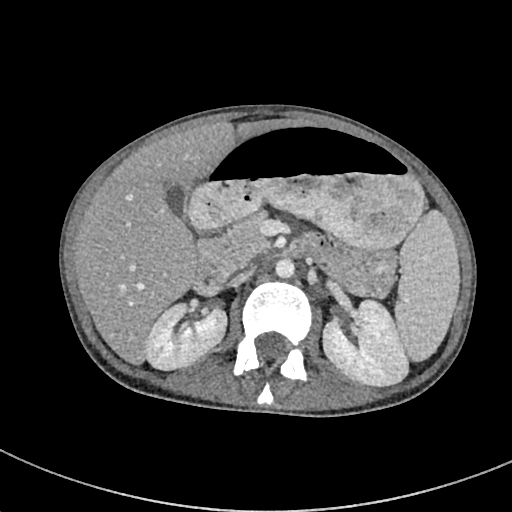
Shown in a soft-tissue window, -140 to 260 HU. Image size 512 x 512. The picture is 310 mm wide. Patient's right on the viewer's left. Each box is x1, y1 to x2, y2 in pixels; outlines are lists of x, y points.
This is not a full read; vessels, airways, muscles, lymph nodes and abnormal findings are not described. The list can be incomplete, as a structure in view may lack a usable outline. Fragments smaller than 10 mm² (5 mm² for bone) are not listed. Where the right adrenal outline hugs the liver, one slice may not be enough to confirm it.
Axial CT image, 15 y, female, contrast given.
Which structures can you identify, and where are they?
Liver: outline [284, 119, 303, 119, 309, 123, 279, 125, 249, 135, 231, 146, 200, 177, 171, 181, 165, 185, 162, 191, 164, 209, 174, 221, 183, 224, 193, 238, 195, 273, 190, 287, 163, 309, 149, 326, 142, 344, 142, 363, 135, 365, 118, 355, 88, 313, 74, 264, 78, 227, 97, 190, 127, 156, 166, 136, 220, 122, 232, 122, 237, 126, 245, 122]
Right kidney: outline [179, 302, 186, 302, 188, 308, 175, 328, 177, 331, 184, 322, 203, 319, 218, 308, 226, 315, 225, 333, 194, 363, 171, 370, 158, 369, 147, 361, 145, 343, 159, 316]
Gallbladder: outline [171, 183, 179, 184, 187, 193, 185, 217, 182, 221, 177, 221, 170, 214, 164, 204, 164, 190]
Stomach: outline [283, 126, 345, 130, 382, 144, 403, 160, 421, 183, 425, 208, 402, 241, 386, 249, 362, 249, 271, 205, 265, 205, 217, 231, 191, 227, 187, 222, 190, 188, 238, 143]
Duodenum: outline [200, 265, 209, 266, 215, 269, 220, 274, 223, 280, 223, 287, 216, 294, 211, 296, 204, 295, 196, 292, 192, 288, 198, 266]; outline [297, 238, 301, 241, 302, 256, 300, 258, 286, 256, 271, 257, 274, 254, 283, 250, 294, 239]
Pancreas: outline [261, 210, 267, 211, 268, 215, 258, 223, 258, 230, 268, 240, 270, 244, 268, 250, 241, 265, 225, 279, 217, 268, 199, 261, 197, 241, 200, 238, 221, 238, 247, 217]
Spinal canal: outline [266, 336, 275, 336, 281, 341, 283, 351, 278, 357, 273, 359, 267, 359, 260, 353, 259, 344, 262, 339]
Small intestine: outline [309, 231, 321, 232, 336, 242, 366, 252, 394, 250, 397, 253, 396, 269, 389, 293, 382, 299, 364, 297, 349, 292, 337, 283, 322, 270, 313, 257, 305, 254, 302, 234]
Left kidney: outline [364, 300, 374, 300, 386, 309, 402, 344, 409, 368, 406, 376, 397, 383, 386, 386, 360, 383, 340, 371, 324, 352, 323, 330, 334, 320, 341, 326, 349, 342, 355, 347, 359, 346, 358, 310]
Spleen: outline [433, 209, 443, 214, 453, 233, 459, 264, 459, 289, 451, 320, 440, 344, 427, 358, 415, 362, 408, 357, 394, 316, 401, 275, 400, 252, 420, 219]
Skeleton: outline [267, 282, 295, 286, 305, 295, 311, 313, 309, 329, 296, 344, 275, 330, 257, 335, 253, 343, 258, 366, 245, 369, 236, 375, 234, 366, 238, 346, 245, 337, 242, 320, 244, 307, 252, 292]; x1=258 y1=384 x2=272 y2=403; outline [294, 349, 299, 350, 303, 358, 302, 362, 306, 377, 304, 380, 299, 378, 292, 379, 286, 377, 281, 372, 282, 364, 287, 359, 288, 354]
Outer skin contour: outline [243, 104, 305, 106, 351, 119, 420, 160, 457, 204, 475, 253, 477, 279, 473, 310, 465, 339, 454, 360, 431, 386, 415, 397, 383, 409, 334, 417, 199, 407, 152, 397, 123, 386, 101, 369, 82, 345, 66, 305, 59, 267, 62, 225, 79, 188, 106, 159, 151, 130, 197, 112]